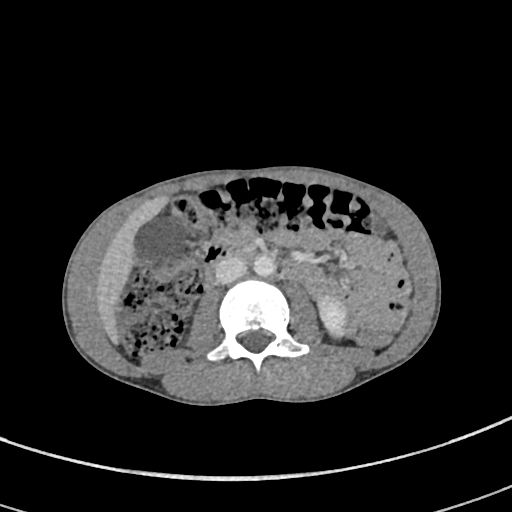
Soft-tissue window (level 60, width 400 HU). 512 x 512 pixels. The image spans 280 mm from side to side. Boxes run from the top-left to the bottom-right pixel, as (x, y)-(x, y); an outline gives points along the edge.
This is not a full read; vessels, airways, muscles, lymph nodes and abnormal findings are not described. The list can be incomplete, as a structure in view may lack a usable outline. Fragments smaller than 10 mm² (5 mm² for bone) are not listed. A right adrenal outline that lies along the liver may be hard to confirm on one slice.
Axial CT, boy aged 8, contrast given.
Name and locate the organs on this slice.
Liver: outline (163, 194) (169, 195) (168, 201) (155, 214) (141, 222) (133, 234) (131, 265) (114, 305) (113, 318) (117, 337) (117, 344) (115, 344) (106, 333) (98, 311) (96, 282) (100, 264) (116, 233) (129, 216) (146, 201)
Gallbladder: outline (161, 216) (171, 217) (179, 223) (185, 236) (183, 251) (178, 256) (168, 260) (155, 261) (146, 259) (136, 250) (136, 233) (145, 222)
Duodenum: outline (212, 243) (218, 243) (247, 251) (256, 250) (257, 253) (253, 260) (253, 266) (250, 267) (235, 257) (227, 257) (220, 259) (216, 262) (214, 266) (216, 282) (209, 283) (204, 275) (202, 257) (206, 246)
Small intestine: outline (227, 230) (256, 236) (341, 232) (393, 239) (399, 247) (412, 286) (404, 323) (396, 333) (365, 326) (352, 339) (347, 339) (350, 311) (341, 298) (324, 292) (313, 300) (299, 282) (280, 276) (282, 261) (291, 258) (323, 267) (343, 288) (350, 281) (349, 261) (343, 248) (303, 251) (256, 237) (255, 248) (247, 249) (217, 241)
Large intestine: outline (247, 176) (320, 183) (349, 190) (365, 199) (379, 213) (389, 231) (380, 237) (349, 231) (255, 234) (225, 229) (201, 250) (200, 268) (205, 289) (193, 307) (179, 344) (173, 349) (150, 353) (140, 361) (132, 361) (120, 345) (115, 322) (116, 302) (136, 256) (150, 262) (168, 262) (185, 251) (186, 231) (169, 212) (170, 200) (178, 194) (211, 188); outline (362, 329) (371, 329) (386, 332) (391, 334) (394, 338) (388, 345) (381, 348) (374, 349) (361, 347) (355, 343) (355, 338)
Left kidney: outline (324, 294) (329, 294) (336, 297) (347, 308) (345, 331) (343, 337) (339, 340) (333, 339) (328, 334) (318, 312) (317, 301) (318, 298)
Bones: outline (248, 280) (269, 284) (282, 294) (289, 312) (286, 331) (295, 342) (307, 347) (305, 353) (293, 357) (270, 354) (258, 366) (247, 357) (234, 358) (228, 354) (215, 359) (209, 357) (226, 336) (220, 321) (220, 307) (224, 297) (231, 288) with a hole (258, 327) (271, 331) (275, 338) (262, 352) (255, 354) (241, 346) (235, 337) (241, 331)
Skin surface: outline (284, 166) (327, 170) (380, 188) (404, 202) (421, 221) (437, 258) (441, 301) (431, 334) (412, 357) (358, 387) (318, 401) (292, 403) (258, 398) (224, 405) (192, 405) (123, 383) (98, 370) (82, 356) (66, 329) (62, 286) (76, 243) (101, 212) (143, 188) (170, 178) (209, 170) (255, 173)